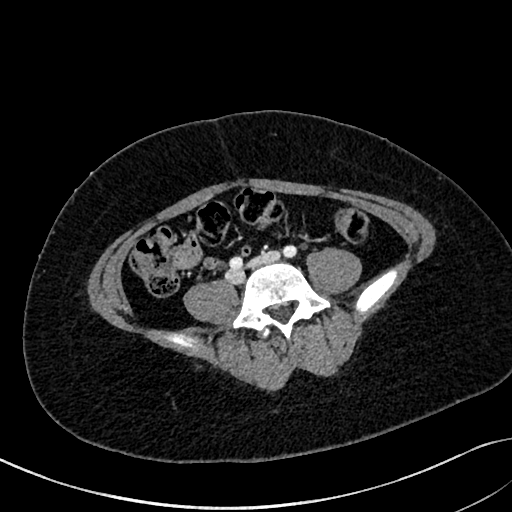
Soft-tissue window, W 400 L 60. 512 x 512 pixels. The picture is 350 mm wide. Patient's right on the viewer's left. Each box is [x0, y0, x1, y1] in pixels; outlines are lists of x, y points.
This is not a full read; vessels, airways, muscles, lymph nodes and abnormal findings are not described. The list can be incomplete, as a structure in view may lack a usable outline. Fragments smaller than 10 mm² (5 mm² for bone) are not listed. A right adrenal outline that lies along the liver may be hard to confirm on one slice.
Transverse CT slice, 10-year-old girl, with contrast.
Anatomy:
| Organ or tissue | Where |
|---|---|
| Small intestine | [172, 231, 203, 269]; [202, 256, 219, 268]; [240, 244, 250, 256]; 5.1 cm² |
| Large intestine | outline 159,225 166,225 171,230 172,241 169,248 169,261 179,276 179,289 172,295 163,298 157,298 152,295 128,262 129,255 136,241 143,234; [195, 198, 232, 246]; [233, 186, 285, 230]; [333, 206, 370, 244]; 31.4 cm² |
| Bones | [171, 336, 191, 345]; outline 270,264 289,265 298,270 311,289 329,303 329,306 315,311 310,317 296,320 292,324 289,337 273,323 266,324 260,330 233,325 242,309 247,281 256,270 with a hole 290,299 296,299 299,304 286,324 281,324 261,311 268,305 284,303; outline 392,271 395,272 395,277 391,285 367,309 364,311 360,310 357,307 357,302 365,289 382,276 |
| Skin surface | outline 258,110 312,114 376,134 436,168 471,197 510,241 510,377 469,401 382,437 272,461 168,465 140,461 87,445 45,411 32,389 24,361 22,330 28,289 52,225 79,185 104,161 133,142 180,124 |